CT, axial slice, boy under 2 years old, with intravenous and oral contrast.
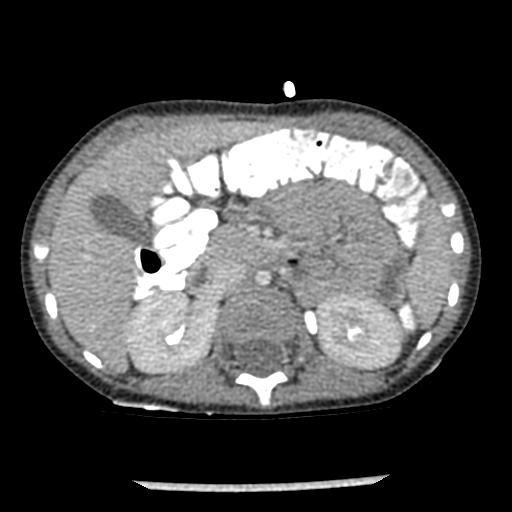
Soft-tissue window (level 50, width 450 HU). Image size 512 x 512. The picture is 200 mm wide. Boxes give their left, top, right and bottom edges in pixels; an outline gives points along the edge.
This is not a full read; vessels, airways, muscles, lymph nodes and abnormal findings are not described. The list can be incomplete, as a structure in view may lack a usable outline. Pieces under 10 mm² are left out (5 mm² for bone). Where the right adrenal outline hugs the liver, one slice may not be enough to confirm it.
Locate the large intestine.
Outline (291, 127) (368, 140) (405, 157) (429, 190) (421, 202) (415, 248) (410, 251) (402, 243) (375, 195) (339, 179) (302, 179) (278, 187) (262, 197) (249, 198) (227, 192) (212, 201) (198, 194) (188, 199) (213, 209) (219, 216) (219, 223) (205, 248) (189, 264) (183, 289) (161, 289) (136, 301) (133, 297) (136, 282) (133, 248) (135, 245) (152, 245) (153, 236) (144, 211) (167, 177) (164, 159) (172, 157) (193, 162) (219, 146); left=396, top=302, right=417, bottom=335.
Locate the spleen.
Outline (429, 196) (437, 202) (447, 225) (451, 245) (451, 274) (441, 310) (432, 325) (424, 331) (416, 319) (404, 277) (416, 252) (422, 204).
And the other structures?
Spinal canal: left=235, top=337, right=285, bottom=378
Liver: outline (222, 122) (261, 122) (281, 126) (217, 145) (192, 160) (165, 156) (165, 178) (141, 210) (109, 190) (95, 191) (85, 200) (87, 215) (99, 230) (132, 244) (135, 278) (131, 304) (123, 322) (127, 368) (122, 372) (112, 371) (72, 337) (50, 285) (50, 241) (66, 190) (103, 153) (132, 136) (173, 126)
Gallbladder: left=87, top=192, right=151, bottom=245
Pancreas: left=207, top=224, right=270, bottom=264
Duodenum: left=184, top=252, right=214, bottom=295; left=280, top=256, right=305, bottom=283
Small intestine: outline (328, 178) (374, 197) (407, 252) (409, 262) (402, 280) (405, 299) (399, 306) (391, 308) (367, 293) (344, 290) (328, 294) (313, 307) (301, 307) (295, 291) (306, 272) (306, 242) (269, 225) (251, 229) (240, 227) (223, 216) (224, 208) (231, 200) (258, 200) (290, 184)
Right kidney: outline (163, 290) (182, 293) (193, 309) (219, 307) (211, 345) (201, 360) (186, 369) (144, 373) (134, 365) (126, 346) (126, 319) (138, 303)
Left kidney: outline (338, 293) (369, 296) (397, 316) (403, 329) (403, 340) (401, 351) (392, 363) (377, 369) (357, 369) (336, 361) (321, 349) (318, 344) (316, 309) (328, 296)
Bones: left=34, top=245, right=48, bottom=260; left=45, top=293, right=57, bottom=318; left=84, top=351, right=102, bottom=368; outline (277, 371) (282, 372) (286, 379) (284, 381) (277, 383) (271, 389) (269, 402) (264, 405) (260, 401) (260, 397) (257, 392) (252, 387) (249, 385) (236, 382) (236, 379) (242, 373) (247, 373) (257, 378) (266, 378); left=418, top=332, right=430, bottom=348; left=441, top=204, right=455, bottom=216; left=447, top=283, right=458, bottom=306; left=450, top=232, right=463, bottom=253
Skin surface: outline (315, 98) (362, 104) (398, 120) (437, 155) (467, 199) (479, 238) (479, 287) (465, 327) (435, 368) (402, 393) (378, 403) (275, 415) (236, 415) (171, 411) (148, 404) (121, 405) (94, 390) (65, 367) (45, 345) (30, 315) (22, 284) (20, 248) (30, 206) (44, 181) (67, 152) (105, 118) (146, 102) (201, 99) (277, 103)